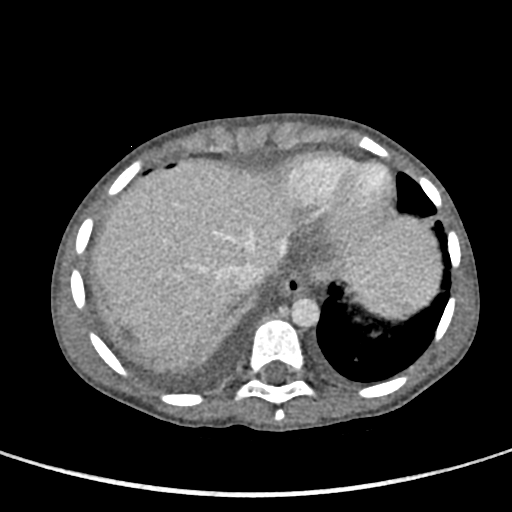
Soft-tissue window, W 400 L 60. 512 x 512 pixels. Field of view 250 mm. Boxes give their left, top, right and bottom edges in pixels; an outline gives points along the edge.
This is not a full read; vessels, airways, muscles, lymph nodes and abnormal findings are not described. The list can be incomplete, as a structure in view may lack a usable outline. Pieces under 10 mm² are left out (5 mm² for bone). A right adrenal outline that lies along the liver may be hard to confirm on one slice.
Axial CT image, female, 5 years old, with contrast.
On this slice:
| Structure | Location |
|---|---|
| Vertebral canal | left=266, top=362, right=287, bottom=382 |
| Left lung | outline (444, 294) (446, 301) (427, 346) (408, 365) (382, 379) (358, 381) (343, 375) (327, 359) (318, 342) (318, 323) (322, 307) (328, 300) (342, 307) (341, 311) (349, 325) (369, 343) (393, 340) (399, 342) (408, 331) (423, 324) (426, 316); outline (400, 173) (403, 173) (406, 176) (408, 176) (423, 191) (423, 193) (429, 199) (429, 201) (434, 207) (434, 211) (432, 213) (428, 215) (423, 215) (417, 211) (410, 211) (408, 209) (402, 209) (399, 207) (398, 175); area 14.3 cm² |
| Heart | outline (322, 149) (337, 150) (358, 161) (376, 160) (391, 171) (392, 208) (389, 215) (372, 230) (350, 241) (330, 238) (313, 217) (289, 209) (276, 187) (276, 179) (286, 160) (295, 154); area 18.9 cm² |
| Esophagus | outline (289, 273) (297, 275) (302, 280) (303, 283) (302, 293) (294, 298) (288, 298) (284, 296) (280, 287) (282, 277); area 1.2 cm² |
| Liver | outline (194, 160) (269, 174) (280, 203) (293, 220) (294, 229) (282, 236) (275, 267) (249, 264) (233, 273) (233, 283) (242, 297) (204, 349) (184, 357) (157, 357) (149, 354) (141, 341) (112, 317) (98, 281) (96, 249) (106, 220) (132, 185); outline (392, 218) (410, 218) (426, 224) (438, 245) (437, 260) (417, 269) (364, 283) (353, 283) (344, 270) (343, 247) (373, 232); area 74.4 cm² |
| Spleen | outline (438, 262) (441, 263) (441, 274) (434, 295) (423, 307) (408, 317) (402, 319) (382, 317) (367, 309) (356, 296) (356, 288) (360, 285) (421, 270); area 7.3 cm² |
| Bone | left=71, top=270, right=84, bottom=308; left=76, top=219, right=92, bottom=253; outline (92, 333) (97, 336) (114, 355) (123, 368) (125, 374) (117, 372) (102, 358) (91, 341) (90, 334); left=109, top=162, right=139, bottom=194; left=162, top=394, right=201, bottom=406; outline (252, 380) (257, 380) (263, 384) (276, 387) (284, 386) (295, 381) (302, 381) (312, 391) (312, 393) (295, 395) (285, 401) (280, 402) (269, 401) (256, 395) (243, 396) (237, 399) (238, 392) (243, 386); outline (272, 320) (286, 322) (295, 331) (301, 354) (301, 364) (299, 368) (280, 359) (272, 359) (255, 371) (252, 367) (251, 359) (256, 332) (262, 325); left=359, top=137, right=387, bottom=156; outline (402, 377) (405, 378) (403, 384) (390, 393) (375, 397) (365, 397) (360, 394) (360, 392) (365, 388); left=420, top=178, right=441, bottom=205; left=436, top=298, right=454, bottom=339; left=448, top=232, right=460, bottom=266 |
| Body surface (skin) | outline (268, 113) (314, 113) (359, 122) (398, 143) (436, 178) (457, 211) (473, 254) (479, 290) (475, 334) (464, 355) (446, 374) (407, 403) (383, 415) (287, 432) (175, 425) (102, 393) (82, 379) (68, 363) (58, 344) (51, 314) (52, 272) (58, 247) (84, 197) (108, 170) (136, 147) (187, 124) |